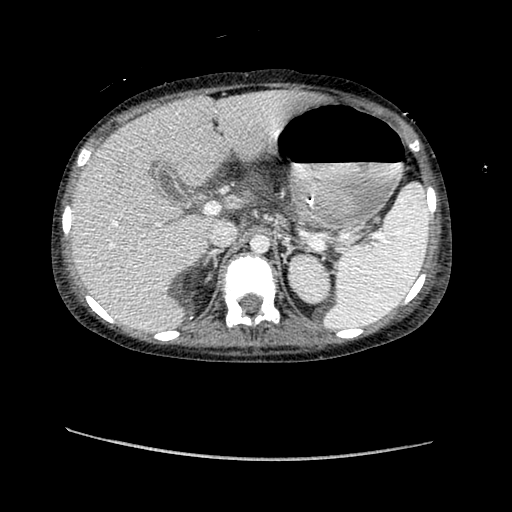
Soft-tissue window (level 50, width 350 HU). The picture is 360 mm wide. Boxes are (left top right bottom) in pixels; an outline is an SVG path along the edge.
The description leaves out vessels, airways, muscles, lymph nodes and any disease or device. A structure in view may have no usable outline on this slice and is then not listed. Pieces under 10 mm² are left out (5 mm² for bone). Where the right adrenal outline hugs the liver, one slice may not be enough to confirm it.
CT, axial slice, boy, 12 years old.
Outlined structures:
Spinal canal: (241 294 261 312). Liver at outline M270 90H311L327 94L332 100L314 103L289 116L251 163H246L232 152L203 184L188 186L166 164L154 166L152 177L169 201L190 214L229 220L237 226L238 233L229 247L208 246L170 282L167 293L184 311L179 325L149 332L124 324L88 289L72 250V205L78 180L87 162L114 132L165 104L199 95L219 99Z. Gallbladder: outline M158 164L164 165L170 171L179 185L191 198L192 202L190 206L182 207L173 202L165 195L158 185L154 174V169Z. Spleen: outline M412 182L422 187L428 212L425 253L413 284L404 297L382 316L354 327L326 328L322 322L336 302V271L340 258L382 225L394 200Z. Stomach: outline M336 102L351 104L390 123L400 134L407 154L405 172L384 205L369 222L352 231L311 225L297 215L290 198L286 164L274 148L277 133L290 118L309 108Z. The right adrenal gland is at outline M212 247H217L224 250L215 256L217 260V264L215 267L214 261L211 258L206 265H204L203 263L209 250Z. The left adrenal gland is at outline M286 238H289L293 244L304 246L308 249H294L288 256L286 263H284L283 255L286 250L284 241Z. Left kidney at (287 253 331 304). Bones: (62 207 71 233); (78 149 90 165); outline M87 296L93 298L106 311L113 321L110 322L96 313L89 305L86 299Z; (155 330 178 340); outline M247 255L258 257L269 266L271 281L274 286L273 306L278 312V321L274 322L271 319L263 318L256 323L255 319L259 315H264L261 310L263 297L251 291L236 299L242 310L241 315L248 317L250 323H237L230 327L226 322L228 314L226 291L229 289L226 283V275L228 267L233 261L240 256L245 257Z; (337 327 362 338); outline M422 274L424 275V282L422 286L419 291L407 302L405 300L406 296L416 280Z; (410 141 418 150); (426 188 436 211). Skin surface at outline M268 68L336 76L361 84L394 104L420 129L437 160L451 222V269L438 305L413 331L387 343L339 357L290 363H234L153 355L119 345L85 327L60 296L50 253L56 196L64 169L77 144L113 108L149 88L205 74Z.